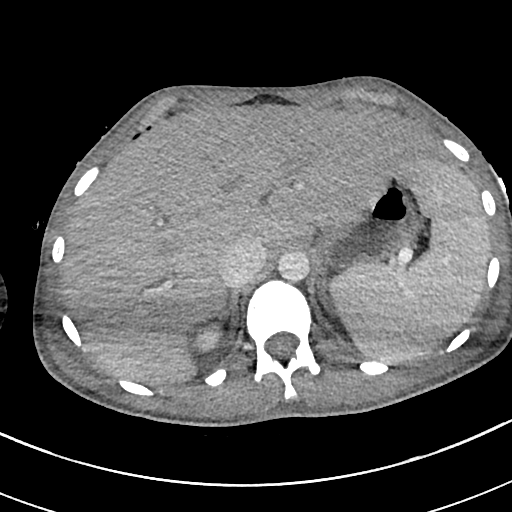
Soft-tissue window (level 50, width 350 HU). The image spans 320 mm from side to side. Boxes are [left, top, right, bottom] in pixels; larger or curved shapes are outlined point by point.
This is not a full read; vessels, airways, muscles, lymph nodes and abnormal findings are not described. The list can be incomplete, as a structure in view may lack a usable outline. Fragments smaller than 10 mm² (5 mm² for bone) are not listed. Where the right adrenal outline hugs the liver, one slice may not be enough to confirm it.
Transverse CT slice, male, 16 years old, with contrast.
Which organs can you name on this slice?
Spinal canal, liver, spleen, stomach, right adrenal gland, left adrenal gland and right kidney.
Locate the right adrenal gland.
Outline 233,289 239,290 237,299 238,324 234,337 230,339 226,336 226,331 230,323 230,313 229,312 224,319 219,319 217,316 218,313 227,304 229,293.
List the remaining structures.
- Spinal canal: [267, 332, 295, 358]
- Liver: outline 332,104 367,104 401,114 430,130 458,166 437,158 419,157 410,164 406,173 393,173 386,179 380,194 358,219 273,249 255,274 227,291 224,305 210,319 189,329 189,352 197,367 195,376 189,381 144,383 126,379 105,368 82,339 63,294 63,268 72,222 82,198 99,174 127,145 158,122 176,114 228,107
- Spleen: outline 420,159 436,160 456,169 477,190 488,244 484,280 471,314 441,344 413,359 378,361 367,357 356,345 334,303 329,285 345,271 366,264 378,263 396,271 406,271 427,253 432,239 432,221 420,207 408,179 410,168
- Stomach: outline 392,176 407,188 416,204 418,228 415,236 386,257 353,264 337,273 332,272 322,258 322,245 327,234 334,228 347,226 364,217 383,193
- Left adrenal gland: outline 320,268 324,268 326,271 325,286 335,310 334,316 328,314 318,298 316,292 316,274
- Right kidney: [194, 321, 221, 351]
- Skeleton: [52, 237, 64, 261]; outline 64,316 69,318 74,325 80,339 79,345 76,344 65,331 62,323; outline 93,168 97,169 95,178 81,194 77,195 74,191 77,183 84,174; outline 121,380 130,381 142,385 147,388 151,392 151,394 142,395 132,393 121,386; [205, 369, 225, 386]; outline 270,281 289,284 303,296 310,319 308,345 319,367 315,374 307,366 296,368 290,375 295,394 287,398 284,394 285,384 277,373 268,372 258,381 255,379 257,346 247,325 250,300 257,289 with a hole 281,330 294,333 300,339 295,351 296,357 290,360 285,369 273,361 263,348 266,339; [360, 361, 387, 374]; outline 445,140 449,140 461,146 468,154 467,160 464,161 457,157 446,146 444,143; [447, 330, 469, 351]; [482, 191, 495, 215]; [487, 258, 499, 287]
- Outer skin contour: [1, 281, 7, 319]; outline 349,76 383,78 422,99 476,146 503,182 510,195 511,211 510,344 472,373 383,409 333,417 284,417 234,427 170,425 131,417 92,403 56,380 37,353 32,330 42,236 64,184 76,164 98,140 136,103 162,88 185,84 299,86